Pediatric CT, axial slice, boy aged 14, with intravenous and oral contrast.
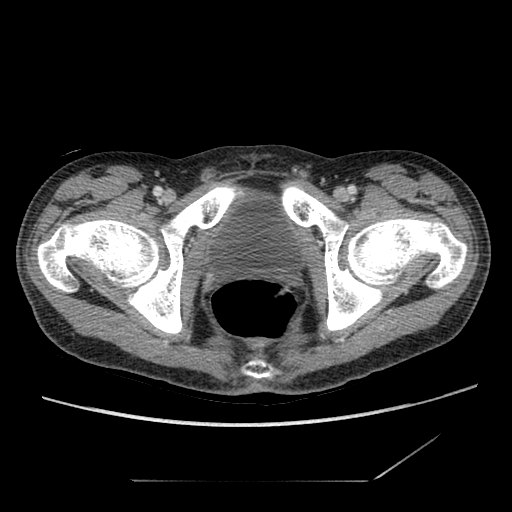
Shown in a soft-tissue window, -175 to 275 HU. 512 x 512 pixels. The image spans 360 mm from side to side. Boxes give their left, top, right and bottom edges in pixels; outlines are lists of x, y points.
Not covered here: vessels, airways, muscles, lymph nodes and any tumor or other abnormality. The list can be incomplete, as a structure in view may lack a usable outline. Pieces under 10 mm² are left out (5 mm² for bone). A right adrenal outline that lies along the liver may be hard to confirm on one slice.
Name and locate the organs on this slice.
- Right proximal femur: outline (93, 221) (121, 222) (150, 236) (159, 252) (153, 273) (137, 285) (120, 287) (87, 260) (66, 255) (64, 264) (77, 280) (78, 289) (67, 293) (51, 285) (40, 268) (38, 246) (47, 242) (62, 225)
- Urinary bladder: outline (257, 195) (272, 195) (280, 203) (299, 238) (303, 265) (283, 273) (250, 272) (221, 279) (209, 278) (205, 272) (209, 239) (234, 201)
- Rectum: outline (246, 277) (283, 282) (297, 295) (298, 310) (291, 328) (281, 339) (270, 345) (251, 347) (233, 340) (219, 328) (211, 314) (209, 297) (213, 289) (225, 282)
- Left proximal femur: outline (392, 220) (443, 224) (457, 241) (466, 245) (465, 259) (459, 272) (442, 286) (430, 287) (425, 280) (438, 266) (441, 256) (437, 252) (423, 251) (404, 267) (392, 283) (375, 285) (361, 279) (348, 260) (352, 239) (368, 226)
- Other bones: outline (216, 187) (232, 188) (235, 197) (214, 225) (203, 229) (193, 224) (183, 236) (179, 304) (182, 326) (177, 333) (164, 332) (153, 325) (128, 300) (141, 286) (153, 279) (160, 269) (166, 270) (169, 267) (170, 254) (161, 231) (162, 227); left=133, top=223, right=137, bottom=227; left=144, top=229, right=157, bottom=240; left=246, top=371, right=270, bottom=377; left=250, top=362, right=255, bottom=364; left=258, top=362, right=264, bottom=365; outline (289, 187) (296, 187) (315, 198) (347, 225) (338, 249) (338, 267) (342, 271) (347, 269) (354, 279) (381, 292) (377, 303) (344, 328) (330, 330) (327, 327) (329, 302) (324, 261) (326, 242) (316, 224) (305, 227) (288, 215) (282, 197); left=351, top=230, right=357, bottom=236
- Outer skin contour: outline (263, 144) (290, 146) (330, 158) (377, 150) (407, 150) (429, 156) (453, 171) (469, 187) (481, 208) (491, 250) (485, 284) (461, 330) (448, 342) (424, 355) (331, 391) (243, 397) (199, 393) (93, 365) (62, 351) (46, 336) (20, 283) (16, 244) (30, 202) (51, 175) (75, 158) (100, 152) (143, 152) (183, 158) (224, 146)